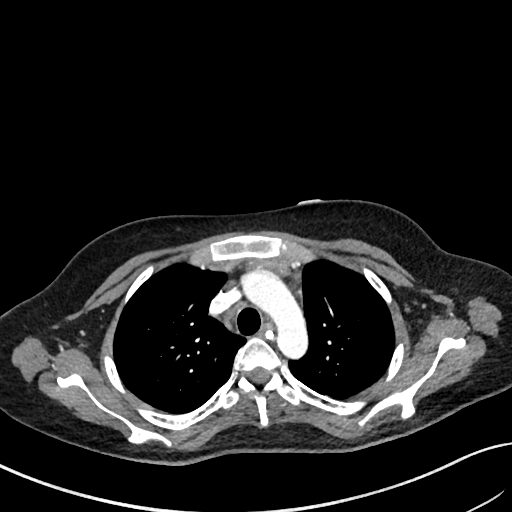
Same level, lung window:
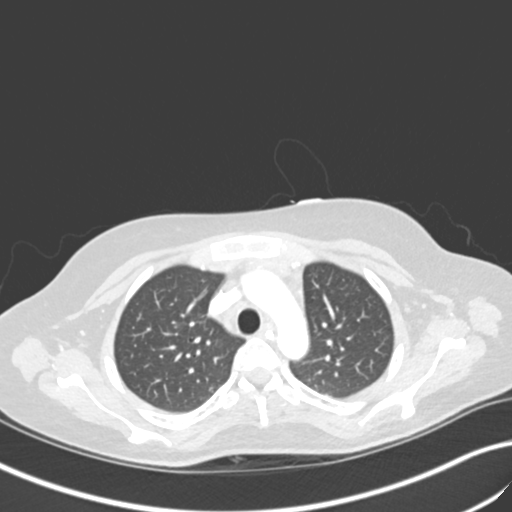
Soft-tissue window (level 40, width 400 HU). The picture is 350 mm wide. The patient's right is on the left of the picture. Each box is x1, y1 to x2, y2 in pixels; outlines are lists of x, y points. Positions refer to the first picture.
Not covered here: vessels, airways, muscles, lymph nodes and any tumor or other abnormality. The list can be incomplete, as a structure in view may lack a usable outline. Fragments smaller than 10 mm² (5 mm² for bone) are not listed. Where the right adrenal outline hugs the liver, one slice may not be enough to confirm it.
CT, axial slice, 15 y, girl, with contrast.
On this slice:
[{"structure": "vertebral canal", "location": ["outline [257, 366, 267, 370, 270, 374, 269, 379, 263, 385, 260, 386, 251, 383, 248, 378, 248, 372]"]},
{"structure": "right lung", "location": ["outline [178, 262, 226, 274, 225, 282, 209, 303, 211, 316, 230, 329, 243, 309, 252, 308, 259, 315, 260, 325, 235, 354, 228, 379, 205, 402, 185, 413, 170, 413, 142, 401, 126, 388, 113, 358, 113, 338, 120, 314, 132, 295, 156, 272]"], "area": "area 68.0 cm²"},
{"structure": "left lung", "location": ["outline [317, 259, 330, 260, 360, 273, 384, 300, 393, 322, 395, 344, 386, 371, 372, 385, 346, 399, 315, 391, 297, 379, 289, 368, 289, 362, 300, 358, 308, 347, 301, 273, 305, 264]"], "area": "area 49.7 cm²"},
{"structure": "esophagus", "location": ["outline [266, 322, 272, 323, 276, 327, 277, 338, 274, 343, 270, 343, 259, 337, 258, 335]"], "area": "area 1.4 cm²"},
{"structure": "bone", "location": ["outline [72, 374, 77, 374, 82, 379, 83, 383, 91, 395, 107, 410, 126, 419, 138, 428, 159, 434, 168, 440, 171, 444, 168, 445, 161, 439, 157, 438, 148, 438, 138, 443, 130, 441, 129, 438, 132, 434, 132, 431, 129, 426, 120, 418, 100, 408, 83, 388, 78, 385, 70, 385, 63, 388, 58, 384, 57, 379, 59, 377, 66, 378]", "outline [106, 356, 112, 360, 115, 366, 117, 376, 123, 388, 122, 392, 112, 384, 108, 377, 104, 363, 104, 359]", "outline [149, 267, 152, 268, 151, 274, 138, 286, 126, 300, 126, 295, 132, 284, 139, 275]", "outline [233, 373, 236, 375, 236, 377, 227, 391, 229, 393, 233, 392, 237, 394, 238, 398, 235, 403, 226, 408, 220, 406, 202, 419, 187, 427, 179, 430, 162, 427, 147, 420, 139, 411, 149, 410, 158, 414, 172, 416, 192, 412, 202, 406, 230, 379]", "outline [250, 235, 278, 238, 281, 240, 281, 243, 285, 245, 285, 248, 280, 246, 279, 253, 270, 257, 246, 256, 221, 260, 214, 260, 212, 258, 212, 251, 210, 248, 212, 244, 237, 236]", "outline [253, 338, 258, 338, 262, 340, 273, 351, 279, 360, 280, 364, 271, 369, 266, 369, 260, 365, 257, 365, 250, 370, 236, 369, 234, 366, 237, 360, 236, 357, 239, 353, 239, 350, 243, 348]", "x1=238 y1=377 x2=254 y2=391", "outline [255, 396, 263, 397, 265, 399, 265, 409, 267, 417, 267, 423, 265, 425, 261, 423, 260, 413]", "outline [283, 365, 295, 379, 322, 396, 344, 403, 362, 402, 363, 404, 359, 409, 351, 413, 341, 415, 308, 403, 302, 399, 300, 399, 297, 404, 294, 404, 285, 399, 276, 388, 267, 390, 264, 388, 275, 373, 278, 374, 281, 379, 283, 387, 292, 387, 281, 370]", "outline [446, 337, 450, 337, 453, 339, 462, 338, 465, 341, 465, 344, 461, 348, 450, 348, 441, 355, 437, 361, 433, 373, 419, 386, 412, 396, 411, 399, 414, 408, 413, 413, 407, 417, 402, 417, 401, 414, 403, 407, 400, 403, 395, 403, 380, 409, 362, 425, 360, 425, 359, 422, 378, 403, 395, 393, 402, 392, 407, 389, 428, 372, 437, 355, 440, 342]", "outline [364, 269, 372, 272, 382, 282, 389, 293, 391, 298, 390, 301, 387, 301, 371, 284, 364, 273]", "outline [400, 344, 403, 347, 401, 363, 394, 376, 387, 380, 394, 352]"]},
{"structure": "body surface (skin)", "location": ["outline [335, 199, 363, 200, 393, 208, 413, 220, 448, 252, 486, 262, 510, 273, 510, 389, 473, 403, 420, 431, 356, 451, 230, 453, 186, 465, 153, 465, 96, 453, 50, 437, 0, 410, 0, 315, 47, 286, 73, 256, 95, 238, 123, 224, 155, 216, 243, 214, 284, 208, 307, 200]"]}]